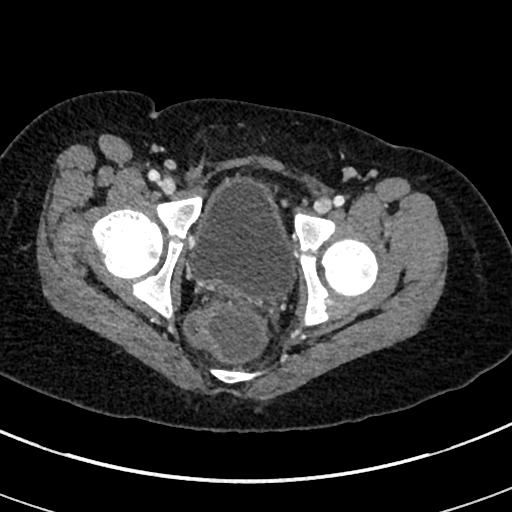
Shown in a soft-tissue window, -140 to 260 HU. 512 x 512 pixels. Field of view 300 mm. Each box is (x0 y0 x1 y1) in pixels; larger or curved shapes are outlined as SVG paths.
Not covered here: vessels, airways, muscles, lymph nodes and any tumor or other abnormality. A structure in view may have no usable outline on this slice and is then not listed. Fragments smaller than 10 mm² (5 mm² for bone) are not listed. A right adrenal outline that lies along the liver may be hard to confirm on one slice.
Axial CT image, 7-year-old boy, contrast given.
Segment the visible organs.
Large intestine: (182 309 204 349)
Urinary bladder: outline M232 176L262 183L275 201L297 275L295 286L276 299H252L224 285L194 281L190 277L202 212L215 187Z
Rectum: outline M213 302L250 308L263 316L268 329L269 342L260 355L246 363L234 365L217 360L206 353L204 349L206 307Z
Right proximal femur: outline M119 210L136 211L147 216L161 233L162 248L158 261L151 269L136 277H120L110 272L105 266V254L98 248L92 237L96 222L105 215Z
Left proximal femur: outline M344 239L363 242L372 251L377 261V272L372 286L358 294L344 295L336 292L328 283L322 265V258L326 250L334 243Z
Other bones: outline M171 241L181 243L182 246L174 264L169 281L171 314L169 317H167L137 297L133 293V285L150 276H155L160 271L165 263L168 245Z; (157 197 201 238); (211 370 254 382); (294 213 334 251); outline M302 255L315 258L316 275L327 292V296L324 299L329 300L330 302L326 301L324 303V311L327 314V319L319 323L306 324L305 322L306 307L308 302V285L300 261Z
Skin surface: outline M103 90L138 92L161 105L200 98H223L310 112L345 122L388 142L423 150L446 161L476 187L510 236V358L466 387L402 413L330 429L270 435L197 433L136 419H111L2 380L1 150L48 108L80 94Z